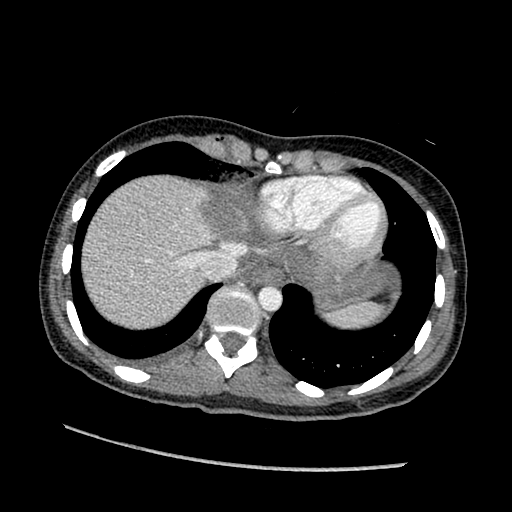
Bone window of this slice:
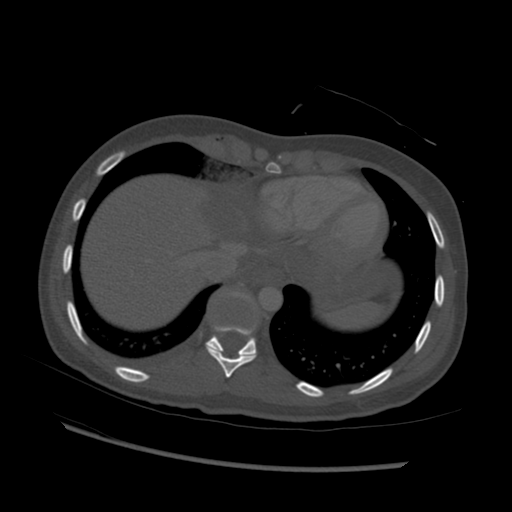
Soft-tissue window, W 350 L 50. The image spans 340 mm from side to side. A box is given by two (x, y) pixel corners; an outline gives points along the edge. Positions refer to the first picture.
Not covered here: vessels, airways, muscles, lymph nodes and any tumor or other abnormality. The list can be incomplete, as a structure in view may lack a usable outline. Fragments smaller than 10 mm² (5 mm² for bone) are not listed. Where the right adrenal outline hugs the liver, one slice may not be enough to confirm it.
Pediatric CT, axial slice, female, 16 years old, with intravenous contrast.
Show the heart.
Outline (307, 174) (342, 175) (361, 180) (374, 191) (384, 207) (387, 230) (379, 250) (371, 260) (351, 273) (329, 273) (313, 244) (298, 236) (270, 233) (258, 220) (254, 201) (261, 182).
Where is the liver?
Outline (149, 175) (170, 175) (189, 180) (238, 206) (249, 221) (244, 234) (247, 251) (236, 258) (237, 267) (232, 274) (206, 282) (170, 320) (155, 327) (136, 329) (119, 325) (96, 309) (84, 286) (81, 254) (90, 222) (104, 200) (127, 182).
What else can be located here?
Right lung: outline (164, 142) (189, 144) (209, 158) (212, 169) (204, 177) (194, 178) (171, 173) (140, 175) (111, 191) (93, 213) (83, 236) (79, 259) (83, 288) (94, 309) (107, 322) (131, 331) (144, 331) (164, 326) (201, 290) (212, 285) (217, 287) (207, 300) (199, 325) (185, 340) (146, 357) (122, 357) (97, 345) (82, 327) (72, 292) (74, 241) (86, 204) (102, 177) (127, 156)
Spinal canal: (220, 331)-(243, 351)
Esophagus: (250, 265)-(285, 286)
Left lung: outline (365, 168) (390, 178) (425, 215) (435, 243) (433, 298) (413, 342) (394, 361) (362, 381) (324, 387) (297, 377) (280, 362) (270, 338) (270, 323) (284, 303) (282, 291) (288, 285) (298, 286) (307, 293) (309, 310) (315, 321) (343, 334) (377, 328) (398, 307) (404, 293) (404, 274) (385, 253) (390, 218) (386, 204) (364, 176) (362, 171)
Stomach: (316, 268)-(387, 310)
Spleen: (325, 302)-(382, 327)
Skeleton: (62, 244)-(72, 273); outline (68, 301) (70, 301) (73, 304) (79, 324) (81, 326) (82, 335) (87, 342) (86, 344) (77, 336) (70, 323) (66, 309) (66, 303); (72, 198)-(85, 221); outline (121, 151) (124, 152) (124, 155) (116, 164) (101, 175) (98, 175) (96, 173) (99, 165) (104, 160); (114, 366)-(149, 382); outline (213, 335) (216, 336) (223, 348) (223, 351) (221, 353) (229, 358) (236, 357) (238, 355) (238, 350) (246, 343) (250, 337) (252, 337) (255, 339) (256, 356) (251, 361) (244, 363) (235, 369) (229, 377) (226, 377) (217, 360) (206, 349) (205, 343); (214, 326)-(252, 335); (232, 292)-(248, 298); (266, 162)-(280, 173); outline (301, 381) (315, 386) (320, 389) (323, 392) (323, 394) (318, 397) (306, 395) (296, 387) (296, 384); outline (388, 368) (392, 369) (391, 374) (385, 381) (378, 386) (357, 394) (349, 393) (351, 390) (358, 388) (368, 380); outline (427, 321) (429, 321) (431, 324) (430, 332) (420, 350) (415, 353) (414, 349) (416, 338) (423, 325); outline (427, 212) (430, 212) (432, 214) (442, 231) (444, 237) (444, 246) (442, 248) (439, 247) (436, 243) (428, 221); (434, 275)-(444, 306)
Outer skin contour: outline (182, 114) (220, 118) (277, 136) (341, 134) (373, 140) (408, 156) (445, 187) (457, 209) (463, 235) (467, 264) (466, 312) (457, 352) (445, 372) (432, 385) (404, 404) (370, 415) (286, 423) (247, 415) (216, 415) (134, 399) (92, 381) (56, 354) (42, 321) (38, 275) (46, 234) (64, 190) (81, 166) (119, 133) (149, 120)